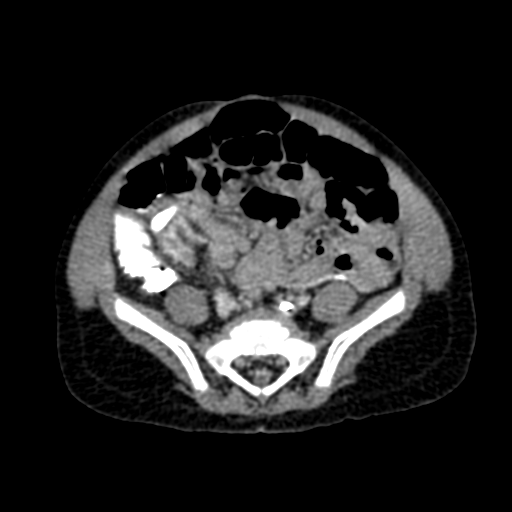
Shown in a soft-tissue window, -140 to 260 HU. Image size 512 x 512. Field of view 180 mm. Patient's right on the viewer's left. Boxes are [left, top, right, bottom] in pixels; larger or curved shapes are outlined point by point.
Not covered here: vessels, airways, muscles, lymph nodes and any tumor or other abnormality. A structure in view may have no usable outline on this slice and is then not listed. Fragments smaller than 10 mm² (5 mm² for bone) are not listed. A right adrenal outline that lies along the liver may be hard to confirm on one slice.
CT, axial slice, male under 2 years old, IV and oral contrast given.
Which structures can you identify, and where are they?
Small intestine at outline 253,97 272,100 307,123 374,154 383,162 401,202 400,264 389,284 373,289 344,272 330,271 304,280 289,281 273,292 265,290 263,299 257,301 237,286 233,267 216,269 210,265 204,243 193,247 197,261 190,268 170,260 156,245 148,217 167,193 166,154 172,152 193,159 209,158 216,152 210,131 215,113 229,102. Large intestine at outline 162,152 165,194 152,207 145,223 153,253 174,270 180,279 163,290 145,292 138,281 124,273 119,264 113,243 113,214 122,180 128,169; outline 203,126 205,126 209,130 209,136 214,147 214,150 210,155 198,158 185,155 170,149 171,146 176,142; outline 329,274 344,275 370,290 370,292 363,293 340,279 331,279 324,281 313,287 303,289 295,290 286,287 289,284 302,283. Bones: outline 118,298 164,330 179,338 187,345 207,385 204,390 195,388 186,368 171,348 147,331 121,319 116,314 115,302; outline 251,320 278,321 288,330 290,338 297,338 311,344 315,349 315,355 302,371 267,395 261,392 255,395 250,392 227,375 218,372 206,357 206,352 211,347 230,338 230,332 234,327 with a hole 269,353 283,355 289,360 290,365 274,383 262,389 251,385 229,366 229,363 240,354; outline 399,291 402,292 404,296 403,308 366,330 345,349 335,367 329,385 316,385 316,380 324,365 329,348 334,340 340,334 367,318. Skin surface at outline 250,87 257,87 268,96 316,96 351,110 400,147 447,205 461,232 469,259 477,331 467,373 462,382 444,397 404,411 347,419 296,433 234,434 180,431 114,419 83,405 68,390 56,349 54,270 68,224 88,186 114,152 158,116 191,102 226,100 234,92.